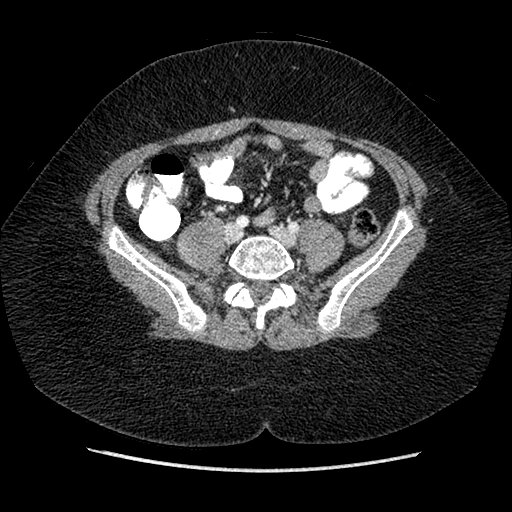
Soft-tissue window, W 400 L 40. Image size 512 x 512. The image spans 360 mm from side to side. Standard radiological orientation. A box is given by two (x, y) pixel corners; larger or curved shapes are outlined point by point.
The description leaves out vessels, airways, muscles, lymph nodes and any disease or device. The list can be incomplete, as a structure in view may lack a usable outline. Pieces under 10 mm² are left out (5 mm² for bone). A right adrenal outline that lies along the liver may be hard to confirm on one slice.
Transverse CT slice, 13-year-old boy, with intravenous and oral contrast.
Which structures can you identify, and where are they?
| Organ or tissue | Where |
|---|---|
| Large bowel | outline (163, 152) (179, 156) (185, 163) (185, 173) (179, 196) (171, 200) (180, 214) (179, 225) (171, 236) (154, 240) (140, 229) (138, 219) (143, 207) (131, 207) (126, 199) (125, 189) (134, 170) (146, 164) (156, 154); outline (208, 151) (215, 151) (217, 153) (217, 156) (211, 161) (205, 161) (196, 166) (192, 166) (190, 164) (189, 157) (192, 153) (201, 153); outline (360, 207) (366, 207) (372, 211) (375, 218) (380, 224) (380, 231) (377, 236) (366, 246) (362, 248) (357, 248) (350, 244) (347, 238) (348, 230) (352, 223) (353, 213) (356, 209); area 25.3 cm² |
| Small bowel | outline (268, 133) (276, 136) (282, 142) (282, 149) (275, 151) (263, 143) (255, 145) (248, 141) (243, 153) (233, 160) (233, 168) (223, 182) (225, 185) (237, 186) (242, 192) (242, 200) (240, 202) (232, 202) (209, 197) (205, 192) (205, 185) (198, 174) (198, 167) (202, 164) (209, 165) (213, 162) (219, 155) (219, 149) (229, 144) (238, 136) (244, 134) (258, 136); outline (269, 206) (273, 206) (277, 211) (277, 216) (275, 220) (264, 227) (257, 227) (252, 222) (253, 217) (259, 215); outline (311, 140) (331, 142) (334, 154) (341, 150) (359, 152) (371, 160) (374, 172) (361, 180) (368, 187) (368, 193) (364, 199) (350, 209) (337, 214) (328, 213) (323, 209) (312, 214) (304, 209) (304, 200) (315, 194) (317, 187) (309, 177) (308, 171) (320, 159) (304, 151) (300, 146); area 31.1 cm² |
| Bone | outline (114, 227) (121, 232) (128, 243) (138, 253) (166, 273) (172, 275) (185, 286) (189, 298) (205, 315) (205, 321) (199, 329) (188, 329) (181, 324) (178, 321) (177, 308) (166, 290) (155, 280) (138, 269) (127, 258) (110, 247) (109, 239); outline (239, 282) (241, 282) (243, 284) (242, 287) (248, 291) (253, 302) (253, 305) (251, 307) (248, 308) (242, 306) (234, 306) (231, 303) (227, 302) (225, 299) (225, 294) (228, 288); outline (262, 236) (276, 240) (283, 246) (293, 262) (292, 268) (274, 278) (257, 279) (243, 275) (230, 265) (229, 262) (232, 254) (243, 240); outline (280, 284) (290, 286) (295, 294) (295, 299) (292, 304) (286, 307) (279, 305) (275, 308) (268, 309) (263, 316) (262, 327) (258, 328) (256, 326) (258, 308) (260, 306) (265, 305) (270, 300) (276, 288) (282, 288); outline (400, 211) (405, 212) (411, 221) (412, 228) (402, 237) (385, 259) (352, 290) (341, 309) (339, 324) (329, 330) (324, 329) (318, 322) (318, 317) (319, 313) (329, 301) (333, 287) (342, 278) (375, 254) (386, 240) |
| Body surface (skin) | outline (251, 38) (321, 44) (380, 73) (466, 156) (499, 195) (509, 213) (510, 294) (497, 338) (479, 379) (468, 393) (451, 405) (394, 433) (340, 446) (289, 443) (269, 433) (218, 449) (178, 449) (143, 443) (98, 427) (49, 400) (32, 379) (14, 338) (1, 294) (1, 225) (44, 166) (107, 94) (148, 64) (212, 44) |